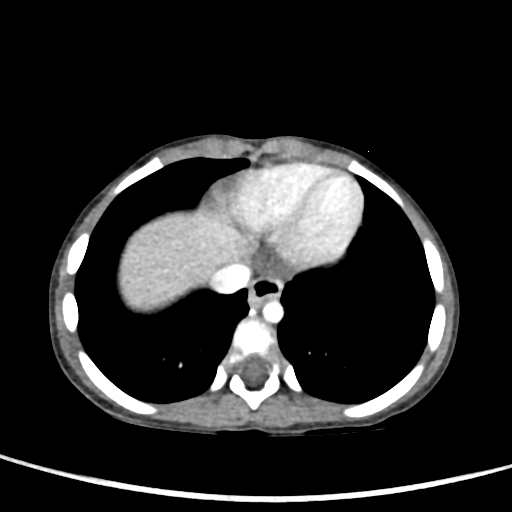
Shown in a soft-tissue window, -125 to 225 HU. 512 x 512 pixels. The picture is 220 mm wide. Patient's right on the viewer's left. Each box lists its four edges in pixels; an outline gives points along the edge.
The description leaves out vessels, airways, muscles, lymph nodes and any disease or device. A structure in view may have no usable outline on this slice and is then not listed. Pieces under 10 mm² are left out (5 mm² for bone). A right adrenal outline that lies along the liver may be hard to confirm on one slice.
CT, axial slice, 5 y, girl, contrast given.
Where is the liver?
Outline (194, 208) (212, 211) (251, 259) (220, 268) (205, 285) (155, 313) (135, 313) (125, 306) (117, 287) (118, 262) (129, 237) (158, 216).
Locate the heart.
Outline (283, 162) (313, 163) (343, 170) (352, 175) (363, 195) (360, 218) (344, 255) (335, 262) (289, 277) (277, 275) (265, 267) (218, 215) (211, 202) (216, 185) (232, 174).
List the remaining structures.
- Spinal canal: outline (254, 356) (263, 359) (267, 363) (269, 368) (269, 376) (267, 380) (260, 386) (249, 386) (243, 382) (240, 376) (239, 369) (241, 363) (245, 359)
- Right lung: outline (193, 158) (242, 158) (246, 165) (214, 179) (191, 205) (155, 213) (125, 236) (113, 268) (115, 298) (119, 307) (130, 316) (138, 320) (154, 320) (203, 292) (231, 296) (244, 291) (247, 312) (235, 324) (211, 382) (200, 393) (174, 401) (147, 401) (116, 385) (86, 350) (78, 330) (80, 312) (76, 300) (76, 277) (92, 234) (109, 206) (133, 184) (171, 164)
- Left lung: outline (360, 179) (390, 198) (411, 225) (423, 249) (433, 287) (433, 310) (425, 344) (411, 368) (382, 393) (364, 401) (346, 403) (313, 395) (300, 384) (293, 364) (280, 347) (278, 327) (286, 315) (282, 293) (288, 284) (293, 284) (296, 279) (341, 269) (350, 257) (364, 227) (366, 196) with a hole (356, 258) (362, 259) (370, 269) (369, 276) (360, 282) (353, 282) (347, 272)
- Esophagus: outline (271, 276) (278, 278) (282, 282) (282, 290) (279, 297) (277, 299) (267, 301) (260, 308) (251, 306) (248, 302) (249, 283) (255, 278)
- Bones: left=62, top=295, right=77, bottom=329; left=68, top=237, right=84, bottom=272; outline (82, 354) (84, 354) (99, 371) (117, 388) (135, 400) (150, 406) (152, 408) (152, 411) (150, 413) (139, 413) (133, 411) (119, 404) (104, 393) (91, 380) (82, 366) (80, 360) (80, 356); outline (154, 159) (157, 159) (160, 162) (160, 166) (156, 170) (120, 190) (117, 189) (121, 182) (128, 176); left=213, top=368, right=225, bottom=388; outline (275, 368) (277, 369) (278, 377) (277, 388) (273, 393) (264, 398) (254, 408) (251, 407) (241, 396) (234, 392) (230, 387) (231, 379) (236, 376) (241, 380) (244, 387) (247, 390) (251, 392) (259, 391) (264, 387) (272, 371); outline (249, 321) (255, 321) (263, 325) (271, 338) (270, 343) (263, 352) (244, 353) (234, 342) (235, 335) (239, 326) (242, 323); left=284, top=367, right=298, bottom=389; outline (417, 367) (419, 367) (421, 371) (413, 385) (404, 394) (387, 406) (368, 415) (357, 417) (351, 416) (347, 413) (347, 410) (350, 408) (364, 404) (382, 395) (395, 386); outline (354, 162) (384, 181) (394, 191) (398, 198) (395, 199) (363, 176) (352, 171) (350, 169) (350, 165); outline (426, 242) (429, 242) (433, 245) (441, 261) (443, 272) (443, 285) (440, 289) (438, 289) (435, 286) (430, 274) (425, 250); left=428, top=307, right=445, bottom=348
- Skin surface: outline (205, 135) (241, 138) (299, 136) (342, 146) (376, 166) (425, 216) (439, 237) (453, 269) (458, 296) (458, 326) (453, 351) (443, 373) (418, 402) (374, 424) (302, 435) (273, 436) (237, 431) (192, 433) (148, 427) (112, 417) (94, 405) (70, 381) (54, 352) (49, 327) (51, 275) (68, 232) (87, 206) (144, 156) (172, 142)